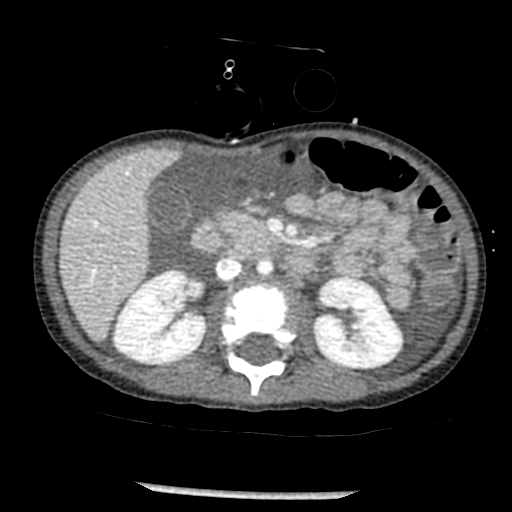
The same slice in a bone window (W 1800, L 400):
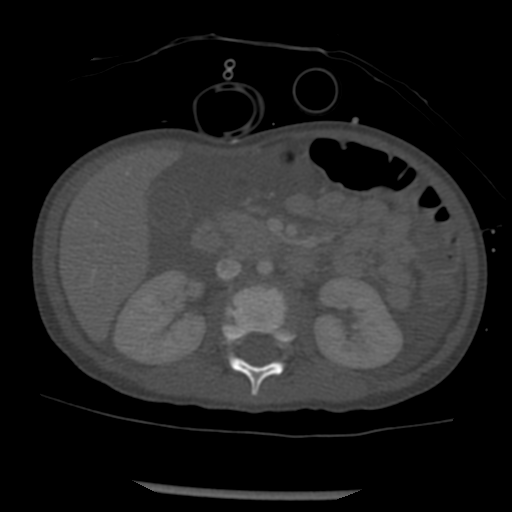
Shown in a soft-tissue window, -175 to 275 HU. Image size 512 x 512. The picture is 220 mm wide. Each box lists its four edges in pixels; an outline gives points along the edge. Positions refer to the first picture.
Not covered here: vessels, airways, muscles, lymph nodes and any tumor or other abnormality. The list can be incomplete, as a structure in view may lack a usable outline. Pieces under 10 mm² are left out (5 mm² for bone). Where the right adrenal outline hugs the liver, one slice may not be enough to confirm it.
Axial CT, 3-year-old male, contrast-enhanced.
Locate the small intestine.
Outline (331, 191) (358, 199) (380, 200) (390, 209) (404, 210) (409, 216) (409, 236) (415, 243) (415, 250) (411, 260) (411, 298) (405, 308) (391, 307) (374, 278) (335, 271) (332, 251) (346, 232) (344, 225) (316, 215) (296, 215) (285, 205) (286, 199) (295, 192) (315, 198).
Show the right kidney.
Outline (169, 270) (180, 271) (189, 278) (202, 281) (205, 289) (201, 297) (191, 300) (184, 286) (173, 298) (174, 315) (165, 328) (167, 330) (181, 318) (200, 315) (206, 323) (205, 331) (197, 347) (184, 357) (164, 363) (142, 363) (116, 350) (112, 339) (114, 327) (133, 292) (147, 280).
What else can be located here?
Liver: outline (144, 149) (175, 150) (180, 155) (159, 171) (145, 189) (143, 212) (148, 240) (147, 268) (117, 310) (104, 339) (95, 342) (82, 327) (64, 291) (59, 267) (62, 227) (76, 194) (98, 170) (122, 155)
Gallbladder: left=145, top=182, right=188, bottom=232
Duodenum: left=190, top=219, right=224, bottom=252; left=283, top=254, right=313, bottom=272
Pancreas: left=213, top=210, right=280, bottom=253
Spinal canal: left=240, top=335, right=276, bottom=363
Large intestine: left=277, top=147, right=299, bottom=167; outline (317, 135) (352, 139) (397, 154) (435, 187) (451, 213) (460, 244) (455, 289) (447, 303) (430, 307) (422, 298) (423, 278) (416, 266) (418, 244) (411, 214) (393, 202) (351, 193) (330, 183) (307, 157) (308, 142)
Left kidney: outline (338, 277) (351, 277) (369, 284) (398, 325) (402, 344) (389, 362) (372, 368) (351, 368) (332, 362) (318, 348) (313, 324) (321, 314) (328, 313) (339, 318) (345, 327) (345, 339) (348, 341) (354, 340) (360, 330) (356, 315) (350, 307) (338, 309) (325, 306) (319, 300) (321, 286)
Bones: outline (264, 284) (285, 294) (284, 299) (287, 309) (284, 313) (284, 322) (280, 327) (295, 336) (282, 347) (271, 333) (260, 331) (250, 331) (229, 344) (224, 342) (226, 339) (222, 326) (226, 323) (234, 323) (234, 318) (227, 319) (225, 314) (229, 305) (232, 308) (234, 307) (232, 297) (244, 288); outline (230, 352) (236, 357) (241, 358) (253, 366) (263, 366) (273, 361) (280, 361) (284, 364) (284, 367) (280, 374) (269, 375) (264, 378) (259, 385) (257, 394) (252, 395) (251, 383) (248, 377) (241, 372) (235, 371) (230, 366) (228, 360) (228, 355)
Skin surface: outline (310, 122) (356, 124) (398, 140) (434, 162) (469, 205) (484, 245) (485, 293) (479, 321) (466, 350) (441, 380) (416, 395) (377, 408) (237, 411) (151, 401) (128, 395) (89, 375) (59, 347) (48, 332) (38, 306) (33, 278) (33, 246) (45, 200) (58, 179) (75, 162) (112, 140) (143, 131) (185, 129) (228, 134)